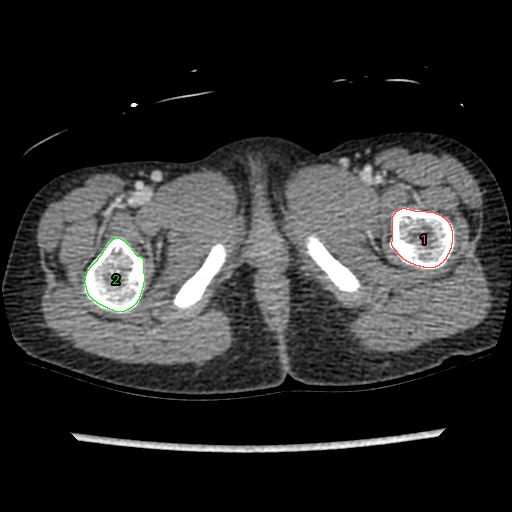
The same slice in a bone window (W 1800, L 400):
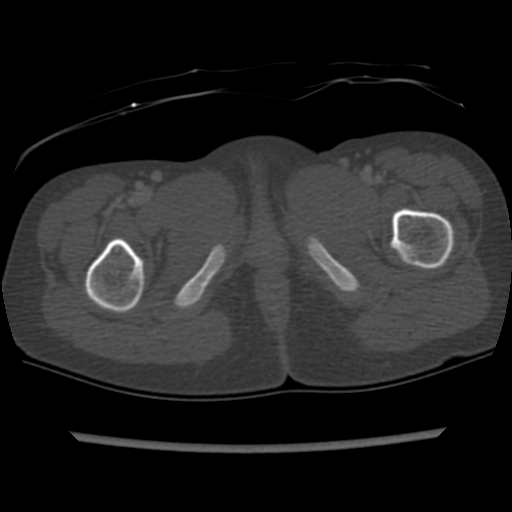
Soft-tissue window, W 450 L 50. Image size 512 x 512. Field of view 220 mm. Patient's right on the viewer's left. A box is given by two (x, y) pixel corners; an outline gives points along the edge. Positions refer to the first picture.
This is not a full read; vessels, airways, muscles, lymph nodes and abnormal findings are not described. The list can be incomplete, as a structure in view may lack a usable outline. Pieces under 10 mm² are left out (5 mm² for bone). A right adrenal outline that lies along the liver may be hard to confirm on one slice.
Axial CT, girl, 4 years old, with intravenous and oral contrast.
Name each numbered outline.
1: left proximal femur
2: right proximal femur
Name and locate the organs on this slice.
Right proximal femur: outline (114, 238) (124, 240) (138, 256) (143, 258) (144, 282) (139, 299) (132, 307) (124, 311) (114, 311) (97, 303) (88, 295) (84, 282) (89, 267)
Left proximal femur: outline (401, 208) (434, 212) (449, 222) (452, 230) (451, 248) (446, 258) (439, 265) (435, 267) (415, 265) (403, 259) (392, 247) (392, 216) (395, 211)
Other bones: outline (217, 244) (223, 246) (225, 251) (224, 261) (205, 287) (201, 297) (195, 303) (188, 307) (181, 308) (177, 306) (174, 303) (176, 295) (182, 286) (203, 265) (212, 248); outline (312, 236) (322, 244) (335, 260) (348, 269) (355, 277) (359, 284) (355, 291) (350, 292) (341, 290) (328, 277) (327, 273) (308, 253) (308, 239)
Skin surface: outline (396, 132) (433, 133) (463, 144) (489, 168) (510, 208) (510, 303) (495, 339) (482, 351) (379, 383) (355, 386) (290, 383) (243, 393) (180, 395) (138, 390) (87, 377) (33, 357) (17, 341) (1, 303) (1, 269) (27, 206) (54, 178) (79, 168) (106, 163) (191, 160) (228, 143) (258, 136) (277, 137) (313, 149) (326, 149) (359, 138)